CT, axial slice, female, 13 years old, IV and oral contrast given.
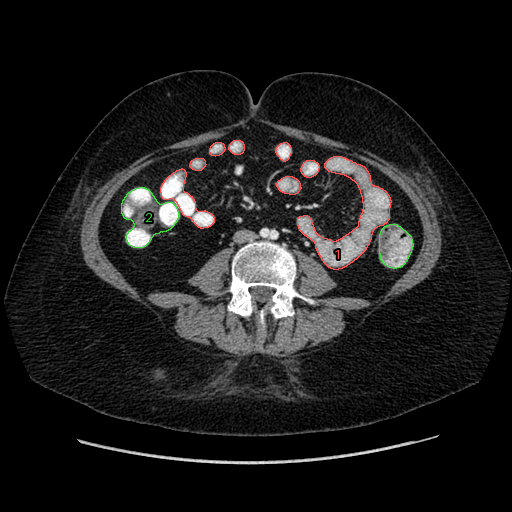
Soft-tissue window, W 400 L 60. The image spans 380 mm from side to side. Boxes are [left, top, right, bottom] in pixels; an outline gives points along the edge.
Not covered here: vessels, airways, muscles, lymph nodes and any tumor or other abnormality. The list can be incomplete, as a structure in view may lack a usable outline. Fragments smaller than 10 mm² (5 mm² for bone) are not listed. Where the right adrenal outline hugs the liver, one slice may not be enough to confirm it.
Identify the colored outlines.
1: small intestine
2: large intestine
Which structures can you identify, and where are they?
Large intestine: [121, 187, 178, 247]; [379, 224, 413, 268]. Small intestine at outline 181,168 184,169 186,172 183,190 192,196 195,201 195,207 198,211 205,210 211,213 214,217 214,222 208,227 198,227 189,217 182,214 177,203 172,198 163,199 161,196 160,187 164,180 173,172; [189, 158, 206, 170]; [209, 142, 225, 156]; [228, 140, 244, 154]; [275, 142, 291, 161]; [276, 176, 301, 194]; outline 333,156 341,156 364,166 370,175 371,183 385,190 391,200 387,222 373,230 369,244 356,259 338,269 330,268 323,262 314,242 304,235 297,225 297,218 307,215 315,231 332,241 341,238 358,225 363,208 360,190 349,177 328,171 324,167 324,163; [300, 160, 319, 177]. Skeleton: outline 257,243 273,244 291,256 295,268 291,286 297,294 309,298 311,303 294,295 289,308 293,313 276,317 271,309 275,305 272,297 277,290 269,285 253,285 247,289 251,296 251,312 248,315 241,315 228,308 233,297 230,290 232,262 242,248; [260, 313, 263, 318]. Outer skin contour at outline 192,70 230,74 256,96 276,80 291,74 320,72 344,76 367,84 392,99 424,130 473,194 511,266 510,292 499,332 481,375 471,387 401,417 356,429 283,437 237,437 232,434 187,433 117,419 34,380 14,338 5,294 18,254 36,217 62,171 112,108 154,80.